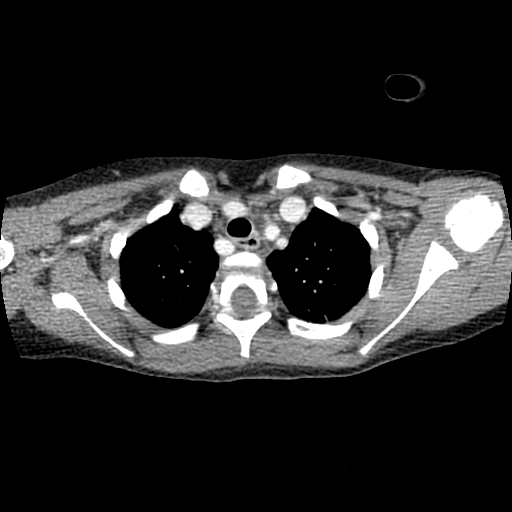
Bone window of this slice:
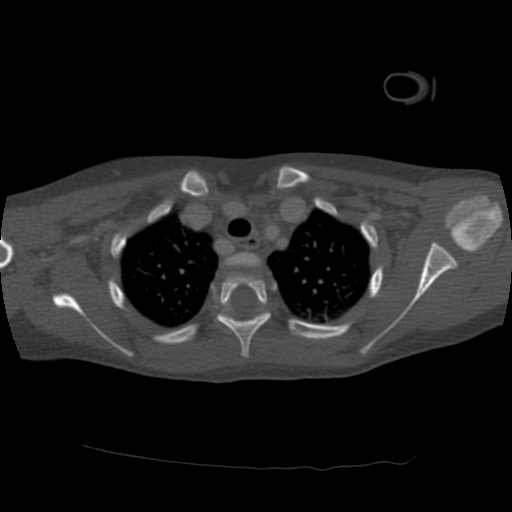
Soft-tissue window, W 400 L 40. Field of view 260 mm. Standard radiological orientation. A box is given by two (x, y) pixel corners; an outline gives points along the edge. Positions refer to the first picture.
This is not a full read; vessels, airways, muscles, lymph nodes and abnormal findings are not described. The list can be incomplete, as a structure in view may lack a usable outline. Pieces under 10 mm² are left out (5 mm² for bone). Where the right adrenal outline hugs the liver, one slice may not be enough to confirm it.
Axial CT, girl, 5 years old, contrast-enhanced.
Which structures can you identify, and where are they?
The spinal canal is at outline (241, 287) (249, 289) (253, 293) (256, 301) (253, 310) (249, 314) (244, 316) (237, 313) (233, 309) (231, 304) (231, 298) (233, 293) (236, 289). Right lung: outline (171, 214) (176, 215) (183, 228) (210, 236) (217, 266) (198, 311) (183, 323) (168, 326) (144, 315) (128, 298) (122, 283) (121, 260) (129, 239). Left lung: outline (315, 209) (356, 229) (369, 248) (367, 285) (360, 297) (335, 317) (325, 312) (320, 317) (313, 316) (309, 309) (305, 316) (293, 313) (268, 265) (268, 257) (288, 247) (294, 231). The esophagus is at (237, 238)-(259, 247). Skeleton: (0, 238)-(13, 268); outline (60, 293) (67, 293) (72, 295) (83, 310) (86, 317) (97, 328) (113, 342) (130, 351) (133, 354) (130, 356) (127, 355) (102, 337) (91, 324) (75, 310) (67, 307) (58, 308) (52, 301) (52, 296) (54, 294); (108, 279)-(124, 308); (110, 230)-(128, 257); (146, 200)-(171, 222); outline (189, 325) (195, 326) (195, 333) (188, 340) (179, 343) (165, 343) (155, 339) (156, 336) (171, 331) (175, 331); outline (190, 170) (195, 171) (205, 180) (208, 188) (208, 191) (205, 195) (193, 196) (181, 190) (180, 185) (182, 179); outline (265, 311) (268, 311) (270, 313) (270, 316) (254, 332) (249, 341) (248, 355) (247, 357) (243, 356) (241, 354) (242, 349) (238, 337) (227, 326) (218, 321) (216, 319) (216, 316) (219, 313) (222, 313) (226, 314) (234, 320) (243, 321) (253, 319) (255, 316); outline (235, 275) (242, 275) (246, 277) (249, 276) (254, 279) (262, 280) (265, 284) (265, 292) (267, 298) (266, 302) (259, 302) (254, 290) (247, 284) (241, 283) (231, 292) (229, 298) (230, 309) (222, 311) (226, 306) (220, 303) (219, 301) (221, 285) (228, 276); (226, 252)-(260, 265); outline (283, 166) (290, 166) (304, 171) (309, 178) (308, 180) (305, 182) (298, 182) (291, 187) (277, 187) (276, 185) (278, 173) (280, 168); outline (291, 319) (301, 320) (312, 324) (333, 326) (350, 323) (348, 328) (340, 335) (324, 339) (311, 339) (293, 333) (289, 327) (289, 321); (314, 200)-(338, 215); (360, 213)-(379, 248); outline (433, 241) (442, 246) (456, 260) (458, 264) (457, 266) (453, 269) (445, 271) (437, 277) (405, 314) (392, 327) (380, 336) (363, 354) (360, 350) (389, 326) (411, 301) (416, 292) (419, 275) (421, 273) (425, 257); (369, 265)-(383, 297); outline (478, 194) (486, 196) (491, 205) (496, 202) (501, 210) (503, 219) (493, 235) (481, 247) (471, 252) (462, 249) (454, 242) (450, 235) (450, 229) (445, 227) (445, 220) (446, 215) (454, 205) (462, 199) (469, 199). Outer skin contour at outline (298, 152) (351, 154) (437, 169) (479, 170) (490, 174) (499, 183) (510, 207) (510, 303) (501, 318) (486, 331) (462, 341) (342, 377) (192, 381) (155, 377) (80, 359) (35, 359) (20, 350) (1, 304) (0, 282) (1, 209) (16, 195) (87, 168) (124, 158) (211, 156) (242, 159).